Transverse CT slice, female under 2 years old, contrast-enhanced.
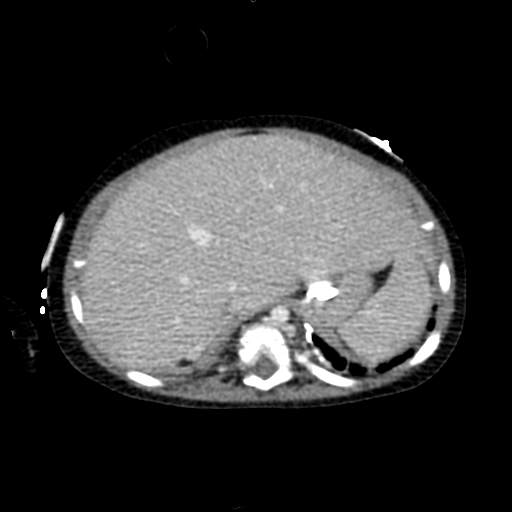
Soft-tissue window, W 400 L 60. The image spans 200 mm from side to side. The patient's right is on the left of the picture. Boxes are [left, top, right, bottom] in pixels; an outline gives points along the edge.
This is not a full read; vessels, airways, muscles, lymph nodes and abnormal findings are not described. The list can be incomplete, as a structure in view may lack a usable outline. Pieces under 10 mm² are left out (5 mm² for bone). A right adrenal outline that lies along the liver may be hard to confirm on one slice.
Outlined structures:
| Organ or tissue | Where |
|---|---|
| Liver | outline 250,134 279,134 307,140 356,162 386,180 414,209 431,249 436,272 430,273 414,251 401,249 376,271 350,268 327,273 250,313 237,316 231,310 224,312 175,364 166,369 142,372 117,363 94,337 83,303 84,263 100,219 122,189 151,168 211,142 |
| Right adrenal | outline 229,312 231,312 231,316 199,357 196,360 186,359 185,355 206,331 216,321 |
| Vertebral canal | [250, 353, 277, 377] |
| Stomach | outline 347,271 359,272 369,276 373,281 372,290 358,309 339,325 330,329 313,313 304,308 295,295 304,286 315,280 |
| Left adrenal | outline 310,315 313,316 328,329 342,343 342,345 339,346 330,339 309,318 |
| Spleen | outline 403,251 414,254 427,275 430,287 428,316 420,336 412,345 383,361 367,364 347,345 337,328 385,283 395,255 |
| Bone | [71, 295, 82, 321]; [74, 261, 83, 266]; [128, 371, 160, 385]; outline 258,326 269,326 279,332 284,341 284,345 287,348 289,359 288,370 291,373 291,376 288,379 267,389 249,385 245,383 244,380 252,375 257,376 262,380 266,380 279,369 278,363 269,353 264,352 261,349 257,352 256,357 249,362 243,361 239,353 244,347 240,341 244,334 248,330; outline 297,355 305,356 308,363 322,368 332,374 338,375 342,378 352,380 353,383 347,386 329,383 314,374 304,362 299,361; [410, 333, 439, 364]; [422, 222, 433, 229]; [438, 263, 450, 291] |
| Body surface (skin) | outline 259,114 314,116 368,133 388,145 438,199 457,232 466,268 463,325 452,352 442,366 415,387 353,403 298,409 196,409 143,401 112,391 83,375 48,345 34,354 27,353 18,340 15,320 19,315 37,316 40,312 44,261 50,238 60,220 95,178 129,147 162,129 195,120 |